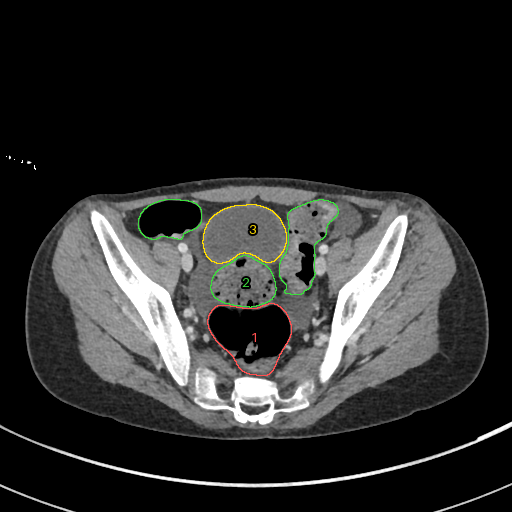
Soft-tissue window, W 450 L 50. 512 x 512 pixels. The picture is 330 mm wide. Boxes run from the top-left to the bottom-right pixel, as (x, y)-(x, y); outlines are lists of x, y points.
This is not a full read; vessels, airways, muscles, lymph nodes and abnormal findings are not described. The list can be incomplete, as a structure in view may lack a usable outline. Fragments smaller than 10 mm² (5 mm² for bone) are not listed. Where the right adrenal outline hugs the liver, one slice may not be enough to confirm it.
CT, axial slice, 5 y, male, contrast given.
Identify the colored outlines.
1: rectum
2: large bowel
3: bladder
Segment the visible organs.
| Organ or tissue | Where |
|---|---|
| Large bowel | (138, 199)-(201, 239); outline (242, 255) (250, 256) (270, 269) (276, 290) (269, 301) (249, 307) (224, 303) (213, 296) (210, 285) (215, 272); outline (318, 199) (333, 202) (337, 206) (338, 213) (327, 225) (325, 236) (314, 245) (315, 274) (310, 287) (301, 294) (285, 293) (286, 285) (279, 276) (279, 263) (288, 244) (287, 214) (297, 206) |
| Bladder | outline (246, 204) (266, 207) (280, 218) (286, 232) (283, 251) (271, 262) (262, 261) (244, 252) (226, 262) (211, 261) (206, 256) (202, 243) (204, 229) (209, 219) (224, 208) |
| Rectum | outline (268, 303) (277, 304) (286, 312) (291, 324) (291, 334) (269, 374) (249, 374) (242, 371) (233, 357) (215, 340) (208, 328) (208, 315) (217, 305) (256, 308) |
| Bone | outline (93, 211) (108, 221) (136, 265) (170, 295) (188, 348) (189, 366) (187, 380) (183, 385) (173, 377) (139, 312) (111, 274) (91, 221); outline (203, 369) (206, 369) (214, 379) (215, 392) (220, 399) (231, 399) (232, 393) (235, 392) (235, 380) (244, 377) (271, 382) (277, 389) (277, 395) (281, 401) (290, 399) (300, 384) (309, 377) (313, 380) (312, 391) (304, 397) (308, 402) (305, 407) (291, 411) (277, 411) (271, 420) (265, 424) (256, 420) (254, 422) (247, 420) (242, 423) (235, 418) (234, 413) (229, 409) (210, 409) (195, 401) (198, 396) (196, 373) with a hole (241, 401) (260, 405) (269, 403) (271, 405) (266, 412) (248, 415) (240, 409) (239, 403); outline (400, 215) (406, 217) (407, 225) (394, 272) (343, 345) (336, 367) (329, 377) (322, 381) (320, 368) (329, 344) (338, 293) (368, 262) (389, 225) |
| Body surface (skin) | outline (240, 176) (296, 178) (362, 190) (405, 192) (425, 201) (461, 238) (483, 285) (488, 342) (481, 368) (471, 383) (439, 405) (364, 429) (307, 439) (238, 441) (151, 431) (83, 411) (53, 395) (38, 379) (30, 362) (25, 335) (25, 306) (32, 262) (55, 224) (76, 203) (89, 196) (125, 194) (195, 180) |